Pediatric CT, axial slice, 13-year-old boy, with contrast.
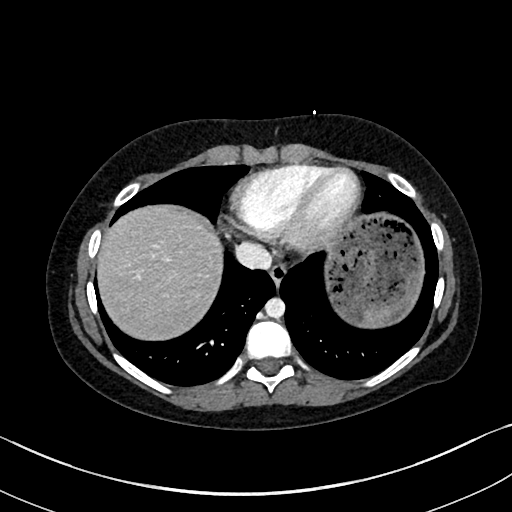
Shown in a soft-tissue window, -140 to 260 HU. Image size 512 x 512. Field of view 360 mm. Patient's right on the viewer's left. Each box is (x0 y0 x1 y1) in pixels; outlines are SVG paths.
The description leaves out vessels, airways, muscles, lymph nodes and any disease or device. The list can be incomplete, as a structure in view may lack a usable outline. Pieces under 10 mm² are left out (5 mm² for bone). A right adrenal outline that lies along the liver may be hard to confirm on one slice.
On this slice:
The liver is at outline M160 204L192 210L211 225L221 247L222 270L213 300L191 328L169 339L145 340L122 331L108 314L100 295L97 265L106 234L118 219L139 208Z. The right lung is at outline M226 250L247 268L265 270L273 280L276 292L256 314L241 353L224 374L202 385L177 387L155 379L118 352L100 319V303L112 321L132 337L152 341L176 337L194 326L211 305L220 284Z; outline M229 164H244L249 169L231 189L213 223L195 211L173 204L147 205L113 219L116 210L140 190L175 171L198 165Z. Heart at outline M286 165L344 166L355 173L360 184L361 198L354 214L328 242L307 255L289 253L259 238L241 221L231 203L233 189L244 178Z. The vertebral canal is at (261 357 278 373). Esophagus: (271 264 284 280). Left lung at outline M365 173L391 185L415 205L431 233L437 254V280L429 318L419 338L382 369L366 377L344 379L316 368L296 348L286 326V303L280 294V285L290 270L311 257L320 256L325 298L331 311L344 324L358 330H385L400 324L413 312L426 277L422 241L414 226L401 215L388 209L364 210L368 189Z. Stomach: outline M381 211L401 218L413 229L422 251L423 278L417 299L405 317L390 325L363 328L346 322L334 310L326 290L325 264L330 245L355 216Z. The bone is at (87 282 96 312); (88 230 100 257); outline M115 354L125 359L169 391H160L133 376L117 362L114 357Z; outline M132 184H137L138 187L136 192L124 202L119 205H116V198L121 191Z; outline M238 359L241 360V364L237 371L225 381L219 383V381L233 368Z; outline M287 365L291 366L293 374L280 380L271 391L261 381L252 380L247 376L248 370L253 367L264 377H272L277 375L281 369Z; (248 321 289 357); (297 359 307 369); outline M413 348L418 349L417 353L403 367L377 383L373 385H367V383L371 379L386 370Z; outline M390 174H395L406 181L413 189L415 193L414 195H408L398 189L390 180Z; (432 224 443 249); (434 278 443 306). Body surface (skin): outline M304 114L355 116L391 130L426 158L452 192L471 232L481 274L477 332L460 369L443 381L356 415L316 425L263 431L198 427L158 419L124 407L86 384L66 364L54 342L48 317L46 270L60 224L90 178L123 146L161 126L204 118L263 120Z.